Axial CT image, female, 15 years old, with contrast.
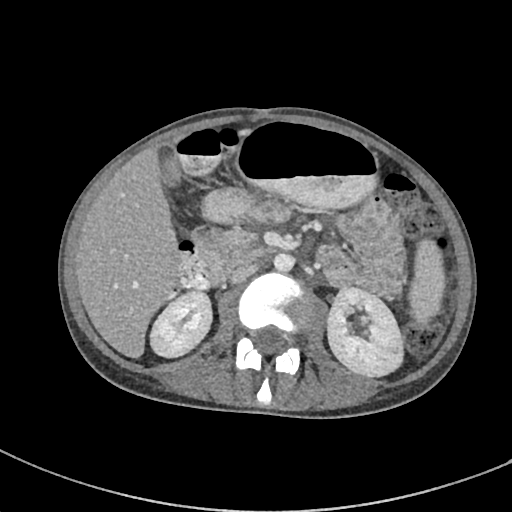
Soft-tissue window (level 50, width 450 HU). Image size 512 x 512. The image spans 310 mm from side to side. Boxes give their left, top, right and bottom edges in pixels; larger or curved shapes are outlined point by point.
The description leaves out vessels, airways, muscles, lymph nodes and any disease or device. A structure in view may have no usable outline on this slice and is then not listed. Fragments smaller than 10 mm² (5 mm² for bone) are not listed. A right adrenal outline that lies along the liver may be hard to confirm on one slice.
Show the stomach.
Outline (271, 120) (314, 124) (358, 138) (371, 150) (377, 162) (375, 191) (353, 207) (328, 209) (300, 205) (245, 181) (235, 167) (240, 143) (249, 132).
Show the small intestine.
Outline (225, 186) (238, 186) (280, 200) (289, 206) (291, 217) (284, 222) (265, 226) (218, 224) (207, 221) (202, 217) (200, 211) (203, 196) (212, 190); outline (375, 195) (397, 213) (404, 233) (402, 244) (406, 253) (406, 283) (402, 292) (393, 299) (387, 299) (361, 285) (334, 286) (316, 259) (322, 244) (335, 246) (350, 257) (353, 255) (338, 229) (338, 216) (363, 206).
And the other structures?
Liver: outline (151, 145) (175, 237) (175, 267) (169, 292) (145, 327) (141, 353) (131, 357) (110, 344) (90, 319) (78, 291) (75, 255) (82, 224) (95, 197) (125, 164)
Gallbladder: left=156, top=143, right=180, bottom=184
Spleen: left=407, top=239, right=444, bottom=322
Pancreas: left=220, top=230, right=257, bottom=251
Duodenum: outline (200, 226) (209, 226) (212, 228) (215, 233) (221, 252) (224, 268) (224, 280) (217, 287) (214, 287) (212, 285) (207, 259) (193, 235) (193, 231); left=226, top=248, right=262, bottom=267
Large intestine: outline (184, 237) (192, 239) (197, 245) (207, 267) (209, 285) (201, 289) (191, 289) (184, 291) (169, 299) (168, 298) (174, 289) (177, 277) (178, 242); left=174, top=125, right=239, bottom=176; outline (385, 166) (396, 166) (405, 171) (417, 182) (420, 198) (436, 205) (446, 223) (455, 251) (458, 278) (455, 307) (439, 343) (423, 358) (414, 356) (406, 348) (402, 327) (408, 321) (419, 325) (428, 324) (439, 315) (446, 287) (445, 257) (432, 237) (411, 239) (400, 214) (380, 194) (380, 174)
Right kidney: outline (194, 291) (205, 294) (211, 303) (212, 322) (208, 331) (193, 348) (183, 355) (165, 357) (157, 354) (150, 343) (150, 333) (154, 322) (172, 301)
Left kidney: outline (346, 286) (362, 288) (378, 297) (389, 308) (397, 323) (403, 344) (403, 360) (399, 367) (385, 376) (371, 377) (353, 371) (330, 348) (327, 337) (328, 314) (338, 292)
Skeleton: left=236, top=338, right=261, bottom=369; left=238, top=273, right=301, bottom=331; left=257, top=379, right=271, bottom=403; left=276, top=348, right=299, bottom=374
Outer skin contour: outline (238, 107) (304, 108) (357, 124) (415, 161) (455, 206) (469, 236) (475, 261) (473, 316) (456, 360) (445, 375) (420, 396) (384, 411) (334, 419) (200, 409) (156, 401) (126, 391) (97, 372) (77, 348) (60, 302) (58, 255) (66, 220) (82, 191) (112, 159) (159, 128) (202, 112)